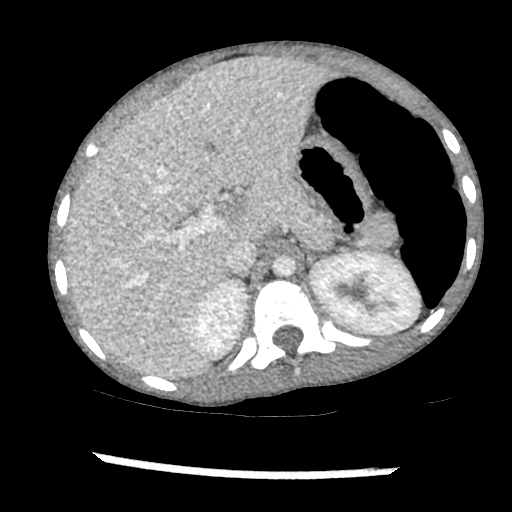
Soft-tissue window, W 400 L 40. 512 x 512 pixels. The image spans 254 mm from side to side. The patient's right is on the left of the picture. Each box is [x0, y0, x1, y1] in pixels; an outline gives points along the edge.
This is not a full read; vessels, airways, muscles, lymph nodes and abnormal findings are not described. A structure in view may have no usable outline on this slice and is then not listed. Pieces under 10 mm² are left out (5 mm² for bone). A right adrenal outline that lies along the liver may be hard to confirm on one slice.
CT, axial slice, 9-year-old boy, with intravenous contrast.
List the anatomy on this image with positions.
[{"structure": "spinal canal", "location": ["outline 285,325 292,325 299,328 302,335 298,345 295,348 289,350 279,347 274,342 273,338 276,330"]},
{"structure": "liver", "location": ["outline 250,55 303,60 343,72 320,82 311,96 292,157 287,230 257,249 253,264 243,277 228,276 209,284 179,318 177,332 181,341 193,353 212,363 205,372 188,378 168,378 133,371 100,346 83,324 74,304 67,273 65,238 76,186 106,141 130,116 205,67"], "area": "about 126.2 cm² on this slice"},
{"structure": "stomach", "location": ["outline 309,134 322,136 336,145 352,162 369,193 371,209 350,241 338,238 326,215 296,175 296,151 302,139"], "area": "about 12.2 cm² on this slice"},
{"structure": "pancreas", "location": ["outline 295,186 303,191 326,220 335,242 331,248 325,251 316,251 304,245 293,233 290,227 290,220 292,196", "outline 382,211 389,212 391,215 396,227 397,237 393,244 387,249 374,249 366,247 360,241 360,229 372,215"], "area": "about 7.3 cm² on this slice"},
{"structure": "large intestine", "location": ["outline 345,74 368,79 388,96 428,119 455,165 469,220 465,256 455,283 430,313 425,310 418,286 398,256 399,230 393,214 378,203 357,165 338,144 319,130 310,112 314,94 321,83"], "area": "about 44.5 cm² on this slice"},
{"structure": "left adrenal gland", "location": ["[305, 250, 318, 267]"]},
{"structure": "right kidney", "location": ["outline 235,277 244,282 247,292 243,327 235,345 225,356 216,360 208,359 194,351 182,339 180,322 206,290"], "area": "about 9.7 cm² on this slice"},
{"structure": "left kidney", "location": ["outline 360,250 390,255 407,270 421,298 419,314 408,327 388,335 357,333 335,321 317,300 309,281 313,265 333,254"], "area": "about 18.2 cm² on this slice"},
{"structure": "skeleton", "location": ["[55, 261, 68, 294]", "[57, 195, 69, 226]", "[79, 329, 104, 358]", "[86, 144, 97, 155]", "[143, 376, 175, 390]", "outline 275,281 289,282 300,288 299,291 308,299 317,316 320,331 324,322 330,321 336,329 368,339 369,342 361,346 351,346 335,341 332,351 300,353 297,349 303,339 303,331 299,326 285,323 272,334 272,343 283,350 282,356 261,369 254,367 251,362 258,353 259,345 256,343 253,355 239,367 230,369 229,366 240,352 244,340 256,337 255,302 261,289", "[421, 308, 444, 332]", "[443, 129, 459, 153]", "[462, 176, 475, 202]", "[466, 239, 476, 268]"]},
{"structure": "outer skin contour", "location": ["outline 277,40 325,43 363,54 410,82 452,124 472,160 481,193 482,243 473,283 459,310 433,340 401,362 367,377 221,407 185,405 139,393 101,370 78,346 60,314 48,270 48,230 58,188 91,128 138,83 196,54 232,45"]}]